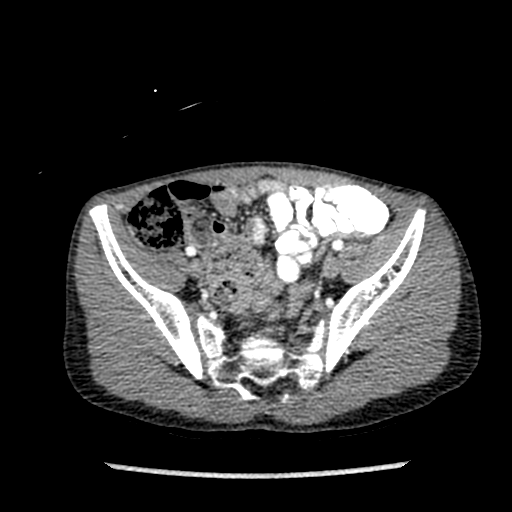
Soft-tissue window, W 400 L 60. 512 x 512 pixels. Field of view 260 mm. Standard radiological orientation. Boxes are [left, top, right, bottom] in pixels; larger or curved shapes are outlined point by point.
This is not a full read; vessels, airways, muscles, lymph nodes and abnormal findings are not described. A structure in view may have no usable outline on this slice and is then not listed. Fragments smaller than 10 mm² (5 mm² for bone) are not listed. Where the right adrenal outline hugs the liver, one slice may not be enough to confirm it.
Transverse CT slice, male, 8 years old, IV and oral contrast given.
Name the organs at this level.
Small bowel and large bowel.
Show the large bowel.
Outline 179,179 210,184 211,195 205,207 254,248 283,283 285,299 274,319 248,321 225,312 210,295 195,246 184,243 171,250 149,250 130,234 126,224 130,209 156,188; outline 331,235 333,235 334,237 328,244 324,253 316,262 314,262 313,260 319,247 323,241; area 27.7 cm².
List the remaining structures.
- Small bowel: outline 249,182 286,182 314,187 361,186 375,193 387,206 388,221 379,234 364,230 326,233 314,246 309,264 301,269 300,277 287,281 278,273 272,245 259,245 240,231 247,221 268,211 267,201 258,199 239,209 232,218 224,217 215,206 213,189 216,186; area 23.9 cm²
- Bone: outline 103,204 107,208 108,220 117,244 133,270 145,282 171,294 181,303 189,319 193,340 199,352 202,370 199,379 185,366 155,325 154,319 114,273 90,215 92,208; outline 420,209 425,212 423,229 410,269 330,370 324,366 317,380 306,387 301,386 300,376 294,371 288,371 265,385 246,375 239,375 240,385 253,397 250,399 243,399 234,387 214,382 208,372 210,359 200,342 197,323 201,316 221,330 221,353 230,359 241,352 250,339 268,340 273,348 280,348 289,355 300,357 307,354 320,322 329,328 334,307 349,289 371,276 390,258 414,214
- Body surface (skin): outline 237,160 288,160 329,166 414,188 433,198 461,240 478,296 481,348 477,364 468,378 449,393 409,413 365,427 316,433 188,431 139,421 84,399 72,385 63,357 66,258 72,228 81,208 93,195 107,188